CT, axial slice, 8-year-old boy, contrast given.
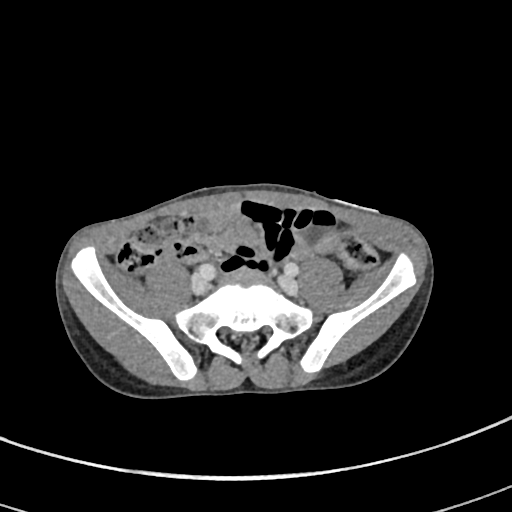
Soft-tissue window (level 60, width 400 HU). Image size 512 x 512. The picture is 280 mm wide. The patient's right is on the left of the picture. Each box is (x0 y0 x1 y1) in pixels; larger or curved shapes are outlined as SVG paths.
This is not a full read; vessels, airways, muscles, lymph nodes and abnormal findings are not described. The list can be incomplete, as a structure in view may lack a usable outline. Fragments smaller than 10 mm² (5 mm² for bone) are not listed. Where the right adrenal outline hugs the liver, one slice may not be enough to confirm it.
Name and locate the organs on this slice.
[{"structure": "large intestine", "location": ["(115 238 163 276)", "(336 230 380 271)"], "area": "7.7 cm²"},
{"structure": "small intestine", "location": ["outline M245 198L278 206L331 210L341 228L335 238L333 253L291 260L268 273L246 270L223 277L211 262L185 265L165 259L164 246L144 247L130 235L135 228L151 220L219 210Z"], "area": "31.9 cm²"},
{"structure": "bones", "location": ["outline M87 247L93 248L103 276L125 306L146 318L160 320L168 327L193 361L195 373L192 377L189 379L178 378L148 339L104 305L84 286L72 268V261L82 249Z", "outline M226 285L244 288L266 286L307 309L311 313V323L263 356L258 354L273 333L269 325L251 331L220 326L215 335L223 345L239 355L240 361L236 362L191 337L176 320L178 313L195 306Z", "outline M402 254L411 263L415 277L414 283L346 331L335 343L319 369L306 371L301 364V360L325 321L332 314L354 308L370 297L384 282L398 257Z"]},
{"structure": "skin surface", "location": ["outline M226 184H280L307 190L395 216L421 233L433 263L431 293L415 334L390 367L372 379L336 389L242 392L168 399L125 395L106 386L90 372L70 342L56 299V270L68 241L80 229L91 224L133 214L193 190Z"]}]